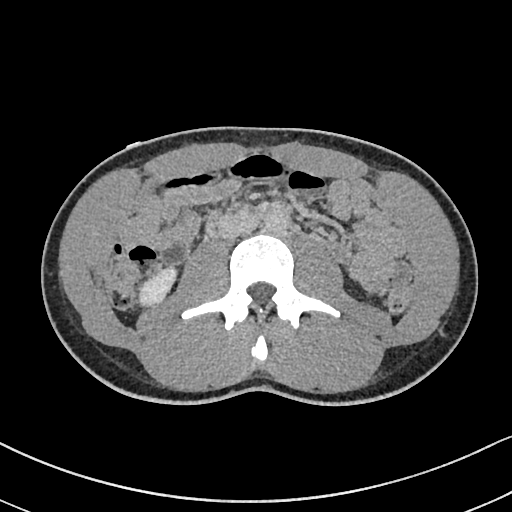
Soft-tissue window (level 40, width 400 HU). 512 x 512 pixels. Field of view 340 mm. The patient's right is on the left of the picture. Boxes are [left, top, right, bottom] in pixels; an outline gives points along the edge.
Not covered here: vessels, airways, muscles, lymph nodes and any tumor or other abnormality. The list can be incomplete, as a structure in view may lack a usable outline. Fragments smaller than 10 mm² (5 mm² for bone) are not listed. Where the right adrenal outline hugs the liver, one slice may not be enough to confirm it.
Transverse CT slice, 15-year-old boy, with contrast.
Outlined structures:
Small intestine: outline 255,153 268,154 293,171 309,172 328,182 348,180 368,191 373,197 372,207 389,217 405,238 407,253 403,260 412,268 412,281 398,283 382,296 368,292 344,270 323,242 326,238 353,252 352,224 356,216 352,215 346,221 333,218 328,214 325,194 297,195 282,183 272,180 245,183 216,203 196,206 194,209 201,214 202,221 183,263 164,265 163,251 158,246 114,237 125,216 137,205 154,197 164,180 222,170. The large intestine is at outline 117,242 148,244 157,248 162,256 161,267 141,284 137,292 135,305 128,310 120,310 112,306 103,280 106,255 110,247; [387, 284, 413, 314]. The right kidney is at outline 168,266 175,268 177,271 176,278 172,287 165,297 156,305 150,307 143,305 139,300 139,293 142,286 147,280. Skeleton at outline 259,235 274,237 285,244 293,259 293,286 300,293 337,310 340,314 338,317 318,310 305,310 299,315 298,326 294,327 288,319 284,320 278,315 277,304 272,299 276,287 262,280 253,282 246,288 246,293 252,299 247,306 247,314 241,321 236,320 228,330 221,311 206,312 187,319 182,317 186,310 222,298 229,291 233,251 244,240; [251, 336, 267, 360]. The outer skin contour is at outline 211,126 309,128 351,136 402,155 423,169 444,190 460,213 473,243 477,261 477,295 465,332 436,368 395,395 354,405 317,405 264,390 209,403 172,405 120,393 94,377 70,354 50,322 40,281 44,244 58,210 94,167 123,148 166,134.